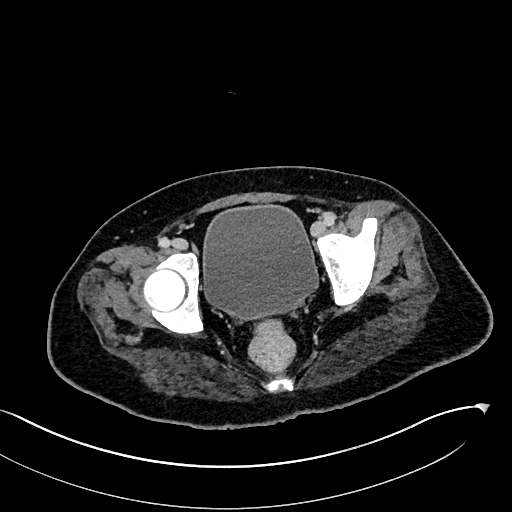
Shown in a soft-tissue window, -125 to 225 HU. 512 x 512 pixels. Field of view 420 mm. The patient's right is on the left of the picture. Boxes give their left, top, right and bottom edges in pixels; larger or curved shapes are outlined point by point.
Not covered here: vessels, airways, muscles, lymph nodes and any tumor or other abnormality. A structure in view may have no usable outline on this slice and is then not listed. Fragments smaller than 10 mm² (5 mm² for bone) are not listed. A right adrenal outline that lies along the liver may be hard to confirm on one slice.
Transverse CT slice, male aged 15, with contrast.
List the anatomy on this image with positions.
| Organ or tissue | Where |
|---|---|
| Head of the right femur | left=144, top=270, right=184, bottom=310 |
| Bladder | outline (270, 204) (290, 209) (301, 221) (315, 261) (319, 286) (293, 309) (240, 319) (217, 308) (204, 295) (204, 237) (210, 222) (219, 212) |
| Rectum | left=247, top=318, right=295, bottom=374 |
| Remaining bones | outline (177, 253) (194, 254) (198, 268) (197, 307) (202, 328) (199, 331) (190, 333) (173, 331) (158, 321) (152, 314) (155, 309) (160, 311) (175, 310) (182, 305) (188, 296) (188, 283) (178, 271) (174, 269) (159, 269) (157, 267) (170, 256); outline (284, 379) (288, 380) (291, 383) (292, 388) (290, 390) (284, 387) (282, 383) (279, 383) (275, 389) (269, 389) (268, 386) (273, 381); outline (372, 217) (376, 220) (376, 232) (371, 278) (363, 293) (355, 301) (339, 305) (334, 299) (332, 283) (317, 245) (318, 239) (332, 233) (355, 237) (361, 231) (363, 221) |
| Body surface (skin) | outline (261, 166) (325, 168) (372, 178) (398, 190) (435, 226) (485, 295) (493, 318) (486, 340) (468, 355) (369, 399) (261, 427) (197, 429) (151, 421) (85, 393) (62, 379) (50, 363) (46, 346) (50, 305) (61, 279) (94, 233) (116, 213) (161, 188) (203, 174) |